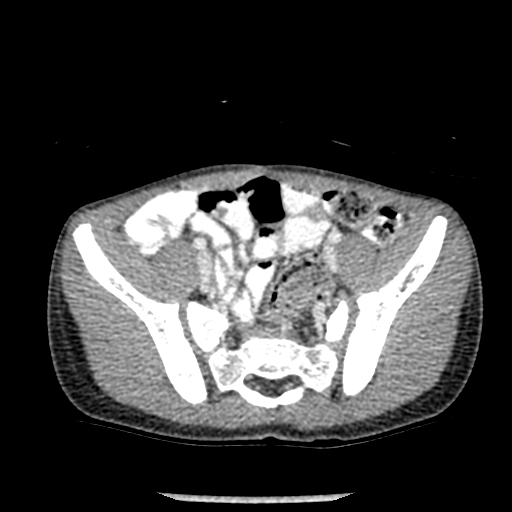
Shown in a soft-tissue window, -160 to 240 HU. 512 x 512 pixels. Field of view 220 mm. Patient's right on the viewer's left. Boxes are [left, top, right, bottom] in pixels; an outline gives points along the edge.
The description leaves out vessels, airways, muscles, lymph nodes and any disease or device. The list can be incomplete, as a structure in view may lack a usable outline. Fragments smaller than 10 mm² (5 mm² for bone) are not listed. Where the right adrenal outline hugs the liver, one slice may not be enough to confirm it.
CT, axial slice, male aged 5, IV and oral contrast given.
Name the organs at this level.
Small intestine and large intestine.
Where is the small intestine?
Outline 263,173 303,188 319,190 321,209 331,222 316,248 296,251 278,260 257,310 249,320 238,316 218,297 213,255 204,236 186,228 149,256 135,250 124,236 126,219 156,194 180,189 218,188; 28.2 cm².
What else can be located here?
Large intestine: outline 311,251 320,252 331,270 334,278 331,297 316,306 289,332 273,334 265,331 260,325 260,312 272,279 285,262; outline 331,187 357,190 386,202 401,212 404,219 403,227 395,236 382,243 375,242 337,223 328,216 321,203 321,192; 13.3 cm²
Bones: outline 87,223 103,254 133,288 156,302 178,304 178,319 183,336 192,349 206,392 205,398 200,402 193,404 181,396 165,371 145,323 88,271 73,235 81,224; outline 191,302 211,311 217,306 227,309 227,326 221,332 223,337 219,337 212,349 214,352 223,347 226,352 234,352 252,337 290,340 306,348 326,345 335,353 337,360 329,385 318,391 294,373 278,378 252,372 246,374 242,383 267,398 275,399 297,388 302,390 297,401 279,403 274,407 256,406 234,389 222,391 213,381 214,375 208,362 213,352 203,350 192,336 186,310; [325, 300, 348, 341]; outline 437,216 445,218 446,227 432,268 398,308 370,380 358,392 347,394 343,387 343,362 360,311 357,303 360,293 377,291 392,280 416,251
Skin surface: outline 219,164 310,166 426,194 456,211 465,223 477,252 483,290 483,319 469,377 444,410 420,422 354,440 208,442 165,437 101,421 83,413 70,401 56,376 47,333 49,273 54,249 65,223 77,210 91,202 181,172